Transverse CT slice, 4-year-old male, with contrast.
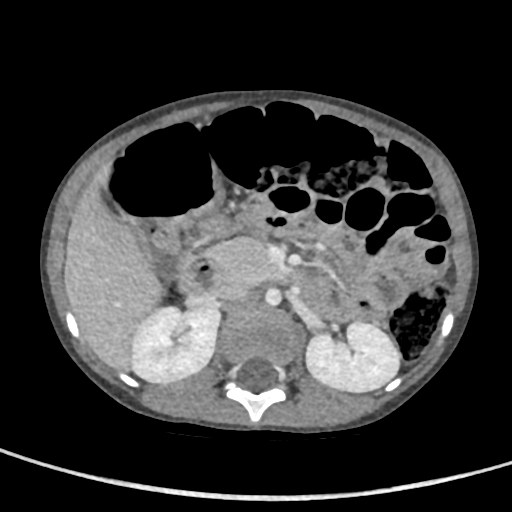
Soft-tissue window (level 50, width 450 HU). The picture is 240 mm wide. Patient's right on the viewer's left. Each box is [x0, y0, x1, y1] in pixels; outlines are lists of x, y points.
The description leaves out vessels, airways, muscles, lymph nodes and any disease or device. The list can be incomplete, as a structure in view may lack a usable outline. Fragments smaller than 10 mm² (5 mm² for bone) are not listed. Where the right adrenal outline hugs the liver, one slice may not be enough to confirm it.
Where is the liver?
Outline 106,162 109,162 106,178 95,187 95,197 105,212 129,230 159,286 157,304 133,330 129,348 130,369 126,372 110,366 92,348 74,315 66,286 70,224 90,181.
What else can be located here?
- Spinal canal: [241, 356, 274, 388]
- Gallbladder: [97, 185, 125, 219]
- Pancreas: [206, 237, 278, 285]
- Duodenum: [178, 248, 222, 295]; [271, 269, 307, 284]
- Small intestine: outline 281,186 301,187 318,196 339,201 366,187 375,187 388,196 405,192 432,194 451,231 447,242 447,271 407,289 378,320 353,319 339,323 318,315 306,305 302,293 313,269 326,271 343,291 348,289 323,244 288,237 268,236 262,239 244,231 220,239 207,239 196,230 196,225 204,218 215,214 238,214 246,207 246,198
- Large intestine: outline 278,99 299,102 349,118 377,134 405,143 429,166 434,188 428,192 408,190 388,194 374,185 365,185 345,198 337,199 289,184 253,193 223,180 223,203 179,233 177,268 169,291 164,295 127,224 125,212 106,185 113,158 131,140 154,128 181,120 203,122 234,106 265,104; outline 436,278 444,279 449,284 450,296 431,344 417,361 408,365 403,361 390,334 387,316 408,291
- Right kidney: outline 166,306 181,311 198,307 213,308 219,311 220,319 211,357 201,369 174,381 152,382 138,375 132,368 132,341 140,323 154,311
- Left kidney: outline 355,322 363,322 381,330 395,347 399,357 398,369 388,382 375,389 359,392 337,389 320,381 311,374 305,362 306,349 311,338 325,335 346,344 346,329
- Bones: [66, 313, 78, 336]; [120, 374, 137, 386]; outline 229,383 233,383 236,387 255,395 277,388 284,393 285,398 281,401 270,404 262,412 259,419 253,421 246,408 240,402 227,396 226,394 228,390 226,386; [386, 379, 400, 390]; [442, 314, 452, 335]
- Skin surface: outline 215,92 318,94 371,108 406,124 432,142 448,160 461,183 473,218 478,250 477,286 467,323 456,346 436,373 400,406 372,423 324,433 282,433 220,430 157,420 122,405 98,387 73,361 56,334 42,290 40,245 48,207 63,177 91,145 114,128 160,106